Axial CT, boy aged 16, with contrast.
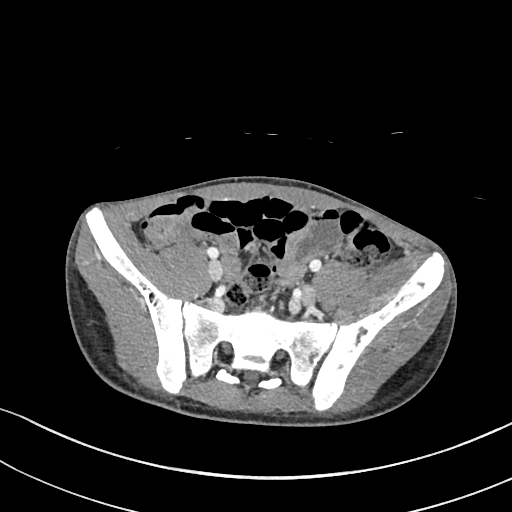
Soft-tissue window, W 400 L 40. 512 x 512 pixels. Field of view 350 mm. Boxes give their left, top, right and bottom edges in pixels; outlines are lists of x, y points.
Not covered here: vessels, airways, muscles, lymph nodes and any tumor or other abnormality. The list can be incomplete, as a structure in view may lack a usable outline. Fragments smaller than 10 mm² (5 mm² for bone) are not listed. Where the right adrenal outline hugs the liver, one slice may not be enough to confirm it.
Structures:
Small intestine: outline (187, 193) (210, 199) (273, 195) (311, 210) (336, 208) (342, 235) (341, 247) (337, 253) (312, 258) (302, 279) (290, 287) (278, 287) (272, 267) (261, 259) (250, 260) (235, 278) (226, 281) (220, 250) (209, 239) (182, 238) (159, 248) (149, 248) (143, 241) (139, 229) (143, 217) (154, 208). The large intestine is at outline (252, 262) (263, 262) (270, 267) (273, 275) (273, 285) (266, 291) (251, 295) (244, 306) (238, 308) (233, 307) (226, 300) (226, 289) (242, 274) (245, 268); outline (347, 209) (355, 210) (361, 214) (389, 238) (392, 250) (388, 258) (367, 268) (355, 266) (346, 260) (346, 240) (340, 228) (339, 217) (340, 213). The bones are at outline (94, 208) (101, 212) (128, 259) (159, 291) (168, 298) (181, 300) (182, 307) (187, 302) (225, 316) (260, 312) (284, 322) (334, 323) (339, 329) (341, 325) (355, 323) (379, 311) (435, 252) (443, 259) (443, 273) (431, 293) (394, 316) (377, 332) (351, 367) (339, 396) (325, 409) (316, 408) (313, 389) (334, 343) (332, 341) (313, 366) (304, 385) (292, 380) (292, 359) (287, 350) (278, 348) (264, 371) (238, 368) (232, 366) (234, 348) (227, 340) (220, 340) (213, 347) (209, 368) (194, 375) (183, 316) (185, 378) (174, 393) (163, 387) (156, 370) (158, 343) (143, 295) (104, 257) (90, 230) (86, 215); left=216, top=369, right=239, bottom=383; left=259, top=378, right=281, bottom=388. Skin surface at outline (234, 176) (289, 178) (321, 186) (414, 230) (444, 252) (455, 277) (455, 318) (445, 354) (432, 377) (417, 394) (388, 412) (352, 423) (315, 427) (260, 425) (193, 417) (152, 405) (116, 390) (92, 369) (74, 335) (66, 296) (66, 255) (80, 216) (94, 204) (173, 192).